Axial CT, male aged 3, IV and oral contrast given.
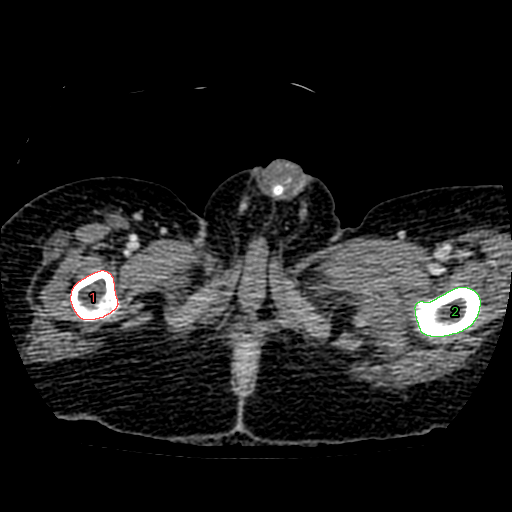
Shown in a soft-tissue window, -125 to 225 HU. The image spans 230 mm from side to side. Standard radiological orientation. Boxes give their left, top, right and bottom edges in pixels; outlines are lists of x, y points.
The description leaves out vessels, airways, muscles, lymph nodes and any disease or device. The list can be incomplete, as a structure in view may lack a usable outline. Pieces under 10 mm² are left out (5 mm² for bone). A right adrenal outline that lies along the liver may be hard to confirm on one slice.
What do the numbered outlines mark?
1: upper right femur
2: upper left femur
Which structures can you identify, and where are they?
Upper right femur at left=70, top=270, right=118, bottom=319. Upper left femur at left=414, top=287, right=480, bottom=336. Body surface (skin): outline (275, 161) (291, 162) (319, 180) (328, 190) (338, 212) (349, 221) (359, 219) (386, 200) (429, 188) (485, 185) (496, 189) (504, 198) (510, 209) (510, 304) (485, 367) (456, 413) (440, 427) (417, 436) (310, 448) (177, 445) (121, 433) (58, 414) (30, 375) (1, 302) (1, 223) (48, 190) (69, 182) (104, 176) (154, 182) (195, 205) (204, 201) (230, 176).